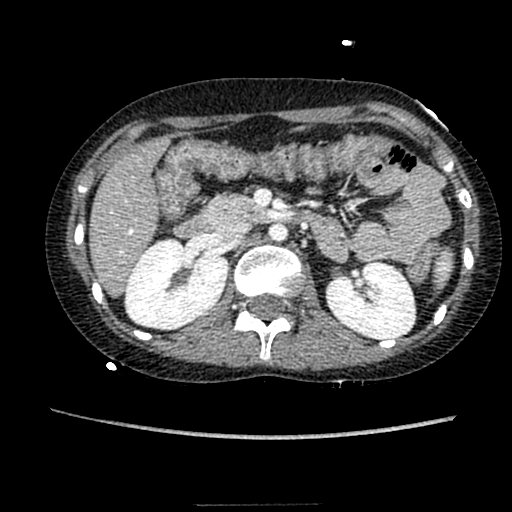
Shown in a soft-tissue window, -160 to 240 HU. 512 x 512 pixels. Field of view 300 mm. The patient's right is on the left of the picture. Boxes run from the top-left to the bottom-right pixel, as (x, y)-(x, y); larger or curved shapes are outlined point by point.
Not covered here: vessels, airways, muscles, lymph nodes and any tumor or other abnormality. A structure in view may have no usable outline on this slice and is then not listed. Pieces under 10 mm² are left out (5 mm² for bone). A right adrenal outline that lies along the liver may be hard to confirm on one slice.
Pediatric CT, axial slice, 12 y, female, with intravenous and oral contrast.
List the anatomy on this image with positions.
Liver at outline (166, 138) (170, 139) (169, 143) (151, 172) (158, 208) (155, 229) (131, 267) (122, 293) (113, 298) (100, 282) (90, 256) (89, 226) (94, 198) (115, 162) (137, 148). The right kidney is at outline (167, 239) (176, 240) (186, 251) (197, 256) (222, 257) (227, 261) (227, 273) (213, 306) (183, 325) (158, 329) (138, 324) (130, 318) (125, 308) (125, 291) (131, 272) (143, 252). Large intestine: outline (347, 134) (379, 135) (388, 139) (361, 158) (351, 171) (318, 180) (284, 181) (253, 173) (229, 180) (195, 171) (192, 176) (199, 190) (187, 204) (184, 214) (168, 220) (161, 213) (156, 172) (164, 167) (169, 149) (181, 140) (207, 140) (262, 153) (279, 144) (328, 145); outline (429, 240) (435, 240) (438, 243) (439, 251) (432, 258) (425, 279) (420, 283) (415, 283) (408, 276) (406, 269) (411, 259). Duodenum at (173, 216)-(213, 237); (256, 208)-(317, 222). Pancreas at (202, 193)-(257, 224). Spinal canal: (249, 294)-(284, 318). Small intestine at outline (392, 139) (443, 175) (447, 183) (440, 192) (451, 213) (451, 226) (436, 237) (426, 239) (406, 263) (385, 258) (359, 261) (349, 249) (345, 261) (338, 263) (319, 249) (310, 224) (321, 217) (336, 219) (348, 237) (365, 221) (384, 226) (388, 224) (383, 218) (383, 211) (400, 196) (403, 187) (388, 195) (371, 194) (369, 188) (357, 179) (355, 169). Left kidney: outline (369, 262) (390, 265) (411, 288) (415, 320) (413, 326) (400, 336) (390, 339) (364, 336) (346, 326) (329, 307) (326, 289) (330, 281) (349, 277). The spleen is at (433, 247)-(453, 290). Bones at (74, 226)-(83, 243); (92, 284)-(101, 300); (135, 331)-(149, 339); (234, 244)-(300, 295); outline (243, 312) (252, 315) (267, 326) (278, 318) (284, 318) (289, 324) (288, 329) (278, 332) (273, 337) (269, 348) (269, 355) (267, 358) (263, 358) (260, 354) (262, 348) (262, 341) (259, 334) (255, 330) (252, 329) (243, 331) (235, 327) (238, 317); (381, 340)-(394, 347); (434, 307)-(445, 323); (445, 163)-(452, 170); (459, 190)-(471, 206); (464, 249)-(473, 267). The skin surface is at outline (212, 78) (336, 78) (384, 84) (421, 103) (463, 145) (481, 169) (493, 195) (501, 229) (501, 267) (485, 311) (448, 353) (422, 369) (378, 383) (309, 383) (276, 376) (255, 376) (210, 385) (181, 385) (145, 377) (111, 359) (74, 326) (52, 286) (44, 247) (48, 209) (66, 165) (86, 139) (127, 104) (158, 90).